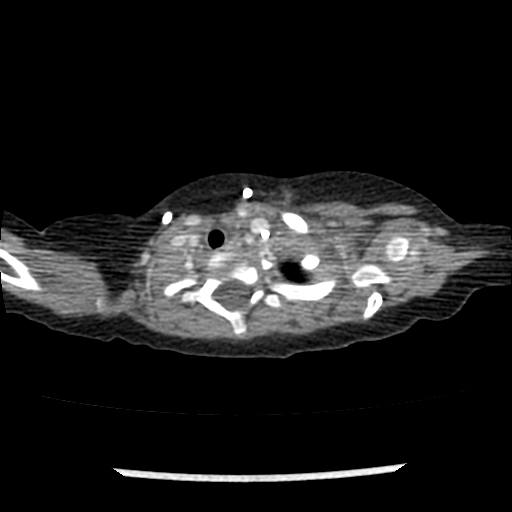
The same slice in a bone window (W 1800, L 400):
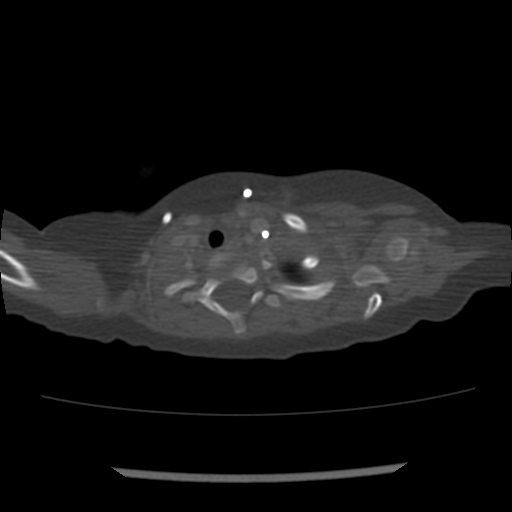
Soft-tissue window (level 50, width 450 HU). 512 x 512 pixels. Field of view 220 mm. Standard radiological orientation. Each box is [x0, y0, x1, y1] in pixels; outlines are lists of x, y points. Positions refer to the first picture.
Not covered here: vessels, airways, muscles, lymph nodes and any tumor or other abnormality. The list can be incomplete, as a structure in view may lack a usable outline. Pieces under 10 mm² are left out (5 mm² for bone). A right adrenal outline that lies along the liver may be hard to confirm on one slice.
CT, axial slice, female under 2 years old, IV and oral contrast given.
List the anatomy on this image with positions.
Vertebral canal: outline 228,282 243,283 247,286 249,292 246,303 237,310 225,306 219,301 216,296 216,289 219,286
Esophagus: [226, 241, 238, 250]
Bone: outline 2,249 21,262 27,268 28,273 35,281 39,288 38,289 23,288 3,280 3,273 14,278 19,278 20,276 15,269 1,256; [166, 280, 193, 293]; outline 210,278 218,280 220,282 213,290 210,297 227,311 238,312 240,314 241,322 245,328 242,332 236,333 234,330 234,326 230,320 211,310 198,300 184,300 183,298 186,293 198,291; [232, 266, 257, 283]; [252, 292, 261, 301]; [265, 295, 280, 307]; outline 331,280 334,282 334,285 331,288 331,290 321,298 316,300 288,299 283,294 273,289 273,287 277,284 302,286 313,285 323,281; [282, 213, 307, 232]; outline 368,265 377,267 389,278 389,280 387,282 373,282 366,286 356,285 354,283 352,276 360,268; [365, 295, 380, 315]; [387, 238, 408, 260]
Body surface (skin): outline 324,172 359,172 389,180 422,196 451,221 502,227 510,241 510,256 506,261 508,280 502,284 491,280 474,285 454,297 439,318 416,313 405,325 382,335 267,355 191,353 135,344 119,337 102,340 74,335 11,312 1,302 0,239 1,226 7,214 43,230 59,220 75,216 139,216 179,188 217,174 301,178